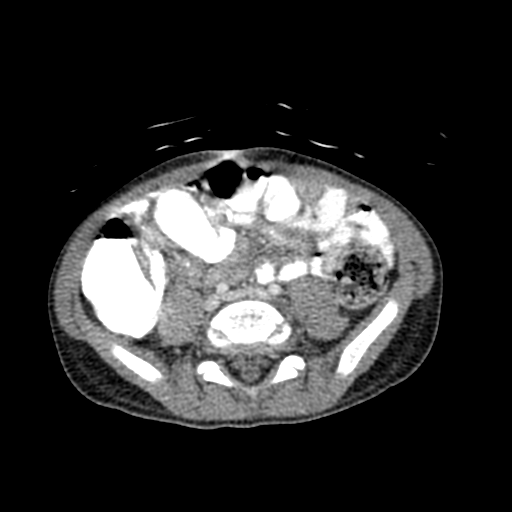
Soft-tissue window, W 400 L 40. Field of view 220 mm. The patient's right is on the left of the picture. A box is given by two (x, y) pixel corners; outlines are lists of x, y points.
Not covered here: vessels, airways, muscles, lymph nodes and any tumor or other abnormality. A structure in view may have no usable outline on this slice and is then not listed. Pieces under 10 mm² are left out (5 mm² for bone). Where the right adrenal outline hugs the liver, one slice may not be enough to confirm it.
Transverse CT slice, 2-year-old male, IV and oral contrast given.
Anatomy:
[{"structure": "large bowel", "location": ["outline (112, 212) (133, 222) (156, 248) (182, 256) (200, 268) (202, 274) (201, 289) (187, 289) (171, 282) (168, 285) (159, 317) (152, 330) (142, 337) (123, 335) (107, 327) (93, 312) (82, 292) (82, 267) (90, 245) (102, 218)", "(182, 158)-(245, 199)", "outline (363, 245) (374, 246) (381, 251) (388, 267) (388, 281) (382, 296) (377, 301) (359, 309) (351, 309) (343, 306) (337, 300) (334, 272) (342, 264) (342, 259) (348, 251)"]},
{"structure": "small bowel", "location": ["outline (247, 165) (330, 182) (367, 201) (381, 215) (389, 232) (395, 252) (393, 268) (390, 268) (386, 254) (378, 244) (359, 242) (343, 251) (330, 280) (314, 273) (288, 282) (272, 281) (268, 284) (250, 279) (239, 283) (224, 280) (204, 289) (205, 271) (199, 264) (171, 248) (159, 247) (132, 218) (115, 211) (143, 194) (168, 185) (218, 201) (229, 201) (242, 187)"]},
{"structure": "bone", "location": ["outline (115, 345) (120, 346) (131, 354) (147, 362) (155, 368) (160, 373) (161, 376) (159, 378) (156, 378) (154, 381) (150, 381) (136, 373) (115, 356) (112, 351)", "(197, 361)-(232, 385)", "outline (248, 300) (264, 302) (274, 308) (289, 327) (287, 337) (279, 343) (260, 340) (250, 343) (231, 342) (224, 346) (215, 345) (208, 336) (212, 320) (230, 304)", "(272, 355)-(304, 382)", "outline (390, 301) (396, 304) (397, 311) (395, 316) (368, 345) (351, 371) (346, 374) (338, 371) (339, 363) (346, 347) (378, 316)"]},
{"structure": "body surface (skin)", "location": ["outline (259, 147) (287, 148) (331, 162) (388, 193) (424, 227) (439, 255) (442, 299) (436, 334) (423, 361) (405, 379) (364, 402) (324, 417) (291, 424) (195, 428) (137, 417) (86, 397) (62, 366) (48, 316) (50, 277) (71, 232) (111, 193) (172, 156) (199, 150) (232, 152)"]}]